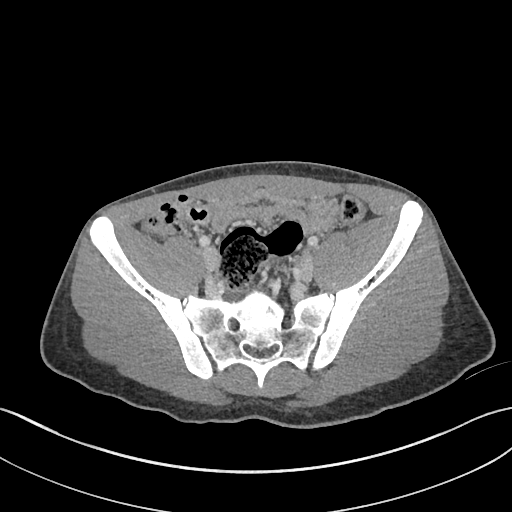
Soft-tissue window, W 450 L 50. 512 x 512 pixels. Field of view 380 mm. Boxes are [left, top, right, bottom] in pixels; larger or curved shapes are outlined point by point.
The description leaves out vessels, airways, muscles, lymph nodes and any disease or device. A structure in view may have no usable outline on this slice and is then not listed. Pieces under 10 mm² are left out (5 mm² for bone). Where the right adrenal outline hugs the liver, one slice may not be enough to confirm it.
CT, axial slice, 15 y, male, with contrast.
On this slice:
Small intestine: outline 258,188 291,198 336,197 338,207 335,225 330,229 306,235 303,224 295,217 285,216 271,227 266,227 252,218 242,218 232,221 218,234 201,225 190,225 186,221 185,212 194,202 213,203 232,200. Large intestine at outline 182,192 187,192 193,198 183,213 185,222 184,229 176,235 167,237 157,237 145,232 141,227 141,222 143,219 163,201 168,200 176,194; outline 287,218 298,221 303,227 304,238 299,248 283,261 264,264 243,290 238,292 228,290 219,272 218,244 222,236 239,225 250,225 266,232; outline 344,195 352,195 362,201 366,206 366,212 363,218 356,224 348,227 341,225 338,221 338,211 340,202. Bones: outline 409,200 416,202 422,210 420,224 399,263 362,300 335,357 323,367 313,366 320,344 318,335 303,369 291,361 281,361 267,371 261,387 255,372 243,363 232,363 220,370 201,335 198,338 212,374 205,379 192,373 185,364 174,333 157,308 113,268 93,243 89,232 94,220 105,216 113,225 116,239 134,269 151,286 178,298 181,303 190,295 210,300 215,296 231,304 254,292 264,294 283,311 280,323 283,330 294,324 294,308 299,301 321,293 334,297 336,292 366,276 389,245 402,206 with a hole 230,317 240,324 237,332 227,328 with a hole 245,343 261,348 277,343 280,347 268,358 254,358 243,350. Skin surface at outline 273,161 311,162 345,168 401,186 422,200 433,214 491,326 494,346 490,357 432,395 366,419 315,429 282,427 261,419 187,423 93,391 47,365 40,349 44,320 74,245 88,220 99,209 130,194 202,170.